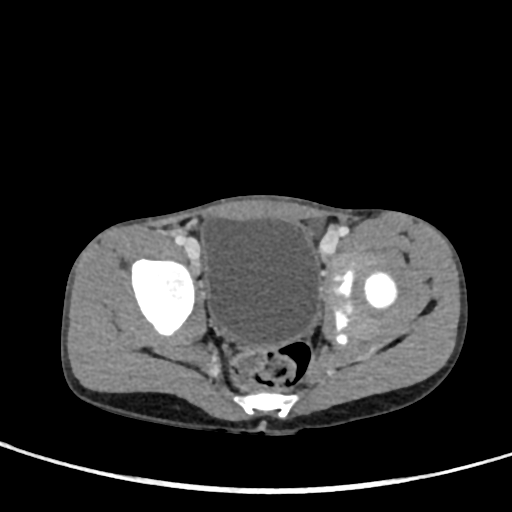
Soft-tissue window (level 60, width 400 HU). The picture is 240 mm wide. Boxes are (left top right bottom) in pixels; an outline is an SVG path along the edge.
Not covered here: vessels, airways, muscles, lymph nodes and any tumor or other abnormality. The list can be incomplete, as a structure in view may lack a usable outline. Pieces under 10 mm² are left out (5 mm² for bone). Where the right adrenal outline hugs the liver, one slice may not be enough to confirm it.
Axial CT, male aged 5, with contrast.
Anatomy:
Large bowel: (302 216 326 241). Bladder: outline M211 214L233 217L275 214L298 222L309 232L320 262L321 301L315 324L308 332L291 341L264 347L242 343L216 325L206 304L200 236L201 223Z. The rectum is at outline M296 340L308 342L313 353L306 374L295 387L285 392L255 388L240 391L235 387L226 368V359L232 349L238 346L276 348Z. The head of the left femur is at (365 270 397 308). Remaining bones at outline M140 259L175 262L182 265L191 278L194 290L192 309L181 325L169 335L161 334L146 318L138 304L132 285V266Z; outline M259 393L296 396L297 398L291 405L288 412L283 417H281L278 414L281 411L280 408L264 410L254 407L252 409L253 412L249 414L234 399L235 397L244 398L246 396L255 395Z; (335 270 352 296); (336 311 348 330). Body surface (skin): outline M258 194L290 196L342 208L394 210L413 215L437 228L457 253L467 293L463 344L445 378L428 394L396 411L287 435H245L174 427L111 413L79 398L64 375L60 335L66 284L83 249L101 232L121 222L223 198Z.